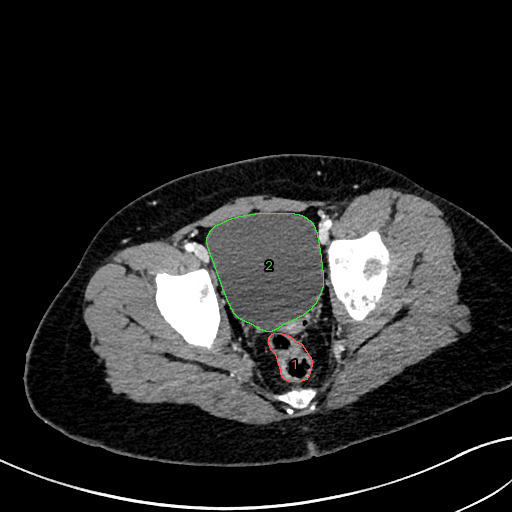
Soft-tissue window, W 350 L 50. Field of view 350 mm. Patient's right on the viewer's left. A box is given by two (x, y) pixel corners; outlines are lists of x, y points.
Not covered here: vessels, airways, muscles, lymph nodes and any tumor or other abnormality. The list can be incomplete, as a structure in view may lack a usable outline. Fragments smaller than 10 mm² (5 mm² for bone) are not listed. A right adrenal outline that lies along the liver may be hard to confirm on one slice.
Axial CT, female aged 10, contrast given.
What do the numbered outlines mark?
1: rectum
2: urinary bladder
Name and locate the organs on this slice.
Urinary bladder at outline (255, 213) (294, 213) (306, 217) (315, 227) (321, 254) (323, 287) (316, 303) (303, 315) (272, 331) (259, 329) (233, 313) (206, 243) (206, 237) (215, 225). The rectum is at outline (273, 333) (288, 335) (303, 345) (312, 360) (311, 370) (307, 379) (301, 381) (289, 381) (281, 376) (276, 356) (268, 344) (268, 337). Skeleton: outline (201, 269) (205, 270) (210, 278) (219, 312) (217, 331) (209, 347) (189, 343) (165, 319) (156, 303) (155, 279) (159, 273) (183, 275); outline (302, 390) (310, 390) (314, 392) (313, 396) (305, 406) (294, 406) (279, 398) (280, 396) (284, 396) (290, 392) (300, 392); (286, 410)-(295, 416); outline (371, 231) (378, 233) (387, 250) (388, 261) (383, 264) (379, 259) (370, 257) (365, 261) (362, 272) (368, 280) (386, 268) (386, 277) (381, 295) (377, 300) (374, 298) (372, 300) (373, 308) (362, 319) (357, 320) (350, 315) (346, 305) (335, 292) (330, 274) (328, 250) (332, 242) (336, 240) (361, 238). Outer skin contour at outline (278, 154) (337, 156) (385, 166) (464, 209) (510, 244) (511, 386) (406, 429) (328, 455) (291, 465) (282, 463) (247, 469) (181, 467) (127, 459) (77, 443) (43, 421) (26, 396) (26, 354) (46, 310) (101, 227) (127, 204) (171, 180) (224, 164).